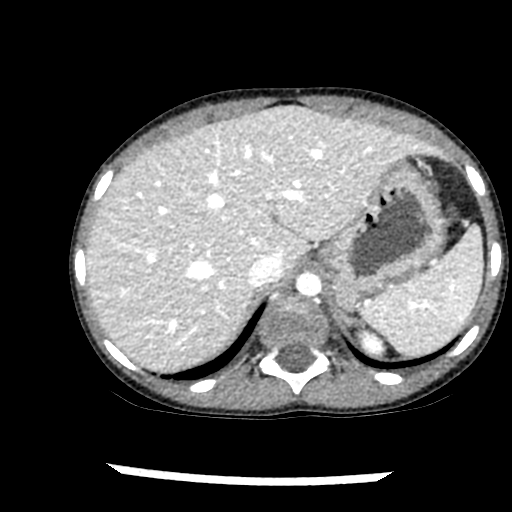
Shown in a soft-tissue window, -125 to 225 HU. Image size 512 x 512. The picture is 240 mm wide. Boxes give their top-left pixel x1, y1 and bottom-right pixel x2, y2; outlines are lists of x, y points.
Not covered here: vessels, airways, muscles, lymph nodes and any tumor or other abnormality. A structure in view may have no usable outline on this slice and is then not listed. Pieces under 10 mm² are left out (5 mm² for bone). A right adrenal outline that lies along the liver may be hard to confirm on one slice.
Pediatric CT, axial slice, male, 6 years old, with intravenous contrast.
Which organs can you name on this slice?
Liver, right lung, spinal canal, stomach, left adrenal gland, left kidney, spleen and large intestine.
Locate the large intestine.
At x1=428 y1=178 x2=441 y2=195; x1=446 y1=200 x2=460 y2=225.
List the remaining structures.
Liver: outline [276, 105, 304, 106, 394, 127, 432, 142, 450, 158, 420, 153, 397, 160, 377, 184, 359, 216, 347, 227, 322, 240, 292, 266, 286, 267, 279, 258, 269, 254, 256, 258, 246, 272, 254, 293, 243, 322, 229, 345, 217, 355, 176, 371, 157, 371, 138, 364, 110, 339, 90, 301, 85, 246, 101, 197, 131, 158, 162, 138, 191, 126]
Right lung: outline [256, 313, 258, 313, 258, 316, 248, 335, 228, 361, 226, 361, 214, 371, 210, 371, 198, 377, 181, 376, 189, 370, 193, 370, 213, 362, 225, 352, 227, 352, 238, 341, 238, 339, 242, 335]
Spinal canal: x1=276 y1=343 x2=315 y2=372
Stomach: outline [403, 159, 415, 167, 441, 205, 447, 223, 445, 244, 421, 267, 388, 280, 353, 311, 346, 312, 333, 299, 331, 285, 335, 272, 320, 256, 320, 248, 360, 217, 380, 182]
Left adrenal gland: x1=338 y1=310 x2=365 y2=327
Left kidney: x1=356 y1=328 x2=385 y2=356
Spleen: outline [473, 223, 480, 230, 482, 242, 482, 280, 473, 309, 459, 331, 437, 349, 415, 357, 403, 355, 357, 309, 379, 293, 439, 262]
Bones: x1=75 y1=250 x2=86 y2=284; x1=94 y1=171 x2=112 y2=199; outline [105, 340, 109, 341, 114, 345, 136, 368, 131, 369, 119, 362, 108, 351, 104, 343]; x1=190 y1=379 x2=215 y2=392; outline [314, 350, 323, 354, 326, 357, 328, 361, 326, 367, 327, 368, 321, 373, 311, 377, 297, 393, 294, 392, 291, 386, 284, 379, 265, 373, 260, 367, 260, 362, 265, 357, 275, 351, 276, 353, 272, 359, 283, 371, 294, 374, 302, 373, 311, 366, 317, 359, 318, 357, 314, 353]; x1=375 y1=372 x2=401 y2=384; x1=452 y1=326 x2=478 y2=354; x1=466 y1=166 x2=484 y2=195; x1=490 y1=243 x2=501 y2=275
Skin surface: outline [319, 86, 378, 92, 420, 109, 455, 134, 485, 170, 510, 237, 510, 287, 487, 342, 460, 374, 438, 390, 398, 409, 375, 415, 329, 417, 288, 413, 260, 419, 204, 417, 178, 411, 137, 393, 119, 380, 100, 359, 84, 332, 72, 296, 70, 244, 76, 216, 91, 179, 103, 162, 133, 133, 188, 100, 231, 89]